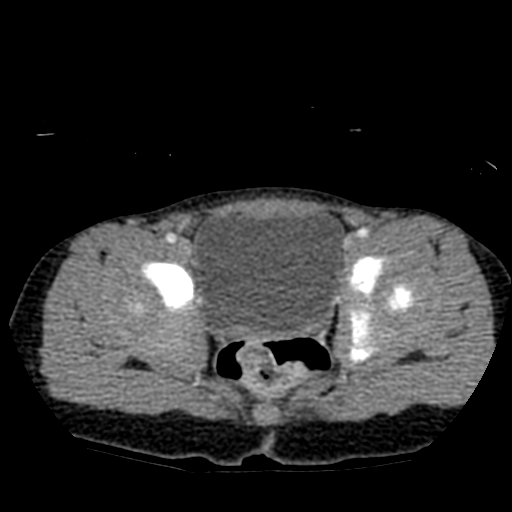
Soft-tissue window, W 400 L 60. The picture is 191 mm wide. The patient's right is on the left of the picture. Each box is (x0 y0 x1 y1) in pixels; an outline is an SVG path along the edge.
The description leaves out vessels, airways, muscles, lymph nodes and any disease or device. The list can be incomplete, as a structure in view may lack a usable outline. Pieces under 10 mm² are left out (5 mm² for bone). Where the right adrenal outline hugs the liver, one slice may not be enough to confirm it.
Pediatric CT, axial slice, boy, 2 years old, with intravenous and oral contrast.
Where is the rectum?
Outline M258 334L321 336L331 351L333 367L327 373L303 381L279 399L253 397L213 375L212 356L223 342L238 336Z.
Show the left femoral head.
Outline M395 281H402L406 283L409 285L413 292L415 298L414 303L411 308L405 311H391L384 302V293L387 287L392 282Z.
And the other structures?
- Urinary bladder: outline M317 213L338 219L344 227L339 282L328 323L307 332L292 328L252 329L244 326L211 329L202 311L196 263V238L204 223L219 216L287 219Z
- Other bones: outline M151 263H169L176 264L181 267L191 279L193 290L192 298L183 306L175 309L167 306L158 288L143 271L146 265Z; outline M365 257L381 259V267L379 271L380 272L376 276L370 292L367 294L358 289H355L350 280L353 274L352 271L354 265L360 259Z; (350 312 371 360)
- Outer skin contour: outline M260 186L308 188L368 204L426 210L461 227L510 268L507 300L510 307L477 383L456 414L428 443L409 453L313 467L269 461L215 465L162 459L93 443L71 431L40 393L13 332L16 301L37 262L63 239L97 222L151 210L206 192Z